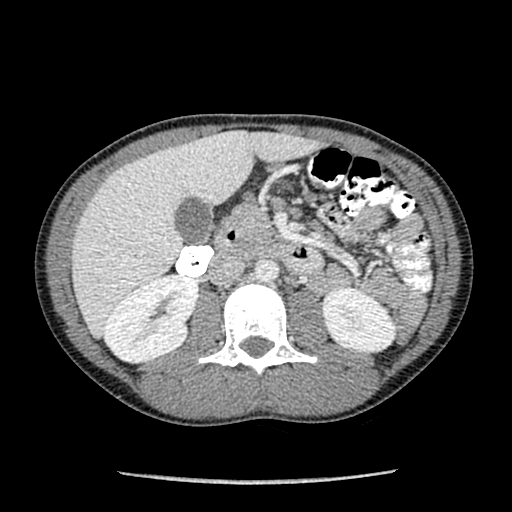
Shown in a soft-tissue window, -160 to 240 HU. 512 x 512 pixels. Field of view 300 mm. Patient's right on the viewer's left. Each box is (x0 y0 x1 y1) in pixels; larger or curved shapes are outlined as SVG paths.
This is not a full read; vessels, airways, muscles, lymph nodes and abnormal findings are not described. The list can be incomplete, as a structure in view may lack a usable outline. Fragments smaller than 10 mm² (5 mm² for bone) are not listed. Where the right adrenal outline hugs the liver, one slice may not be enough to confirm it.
Axial CT image, 12 y, boy, with intravenous and oral contrast.
Anatomy:
Spinal canal: (242 336 270 355). The liver is at outline M229 130L276 132L326 145L282 161L267 162L256 156L240 187L218 205L212 206L197 195L184 197L173 215L181 247L171 267L124 294L107 315L99 338H94L82 315L71 279L74 235L93 195L113 172L128 162Z. Gallbladder at (175 198 213 244). The pancreas is at (236 205 269 236). The duodenum is at outline M230 212L233 214L235 226L242 236L249 239L267 238L312 246L318 249L321 254L324 263L322 268L310 275H295L282 262L274 258L257 257L251 261H243L220 251L215 244L216 229L222 217Z. Small intestine: outline M331 200H335L351 219L369 206L383 208L389 214L387 225L390 228L415 212L421 217L422 227L431 241L428 257L433 277L431 289L425 294L427 309L415 328L399 310L389 308L357 287L338 285L321 293H313L306 287V281L330 262H339L356 277L368 275L391 263L389 254L381 245L368 239L343 240L317 217L315 209Z. Large intestine: (175 245 213 276); outline M331 145L342 146L378 160L385 172L410 192L415 207L402 218L395 216L388 207L381 204L366 205L353 217L347 215L339 204L340 189H319L307 174L310 157Z; outline M394 312H397L400 320L408 328L413 330L411 338L405 345H401L397 342V329L393 317Z. Right kidney at outline M173 274L193 279L199 288L193 311L185 321L187 335L184 342L144 363L122 361L104 340V328L112 312L135 289Z. Left kidney at outline M342 286L364 292L385 308L394 329L393 340L387 347L375 352L359 351L338 343L330 335L322 308L323 299L329 291Z. Skeleton at outline M251 284L272 290L278 295L285 310V333L288 343L297 352L313 356V362L286 361L257 370L241 362L224 365L214 361H200L224 346V312L227 300L237 289Z with a hole M249 335H261L270 339L274 345L263 356L252 358L239 347V343Z. Outer skin contour at outline M207 113L312 114L360 124L424 159L439 173L455 196L467 224L473 255V277L467 306L455 332L437 356L377 406L329 423L256 420L215 427L165 423L136 411L104 390L75 364L54 337L38 299L34 259L42 220L59 188L84 161L120 137L161 120Z.